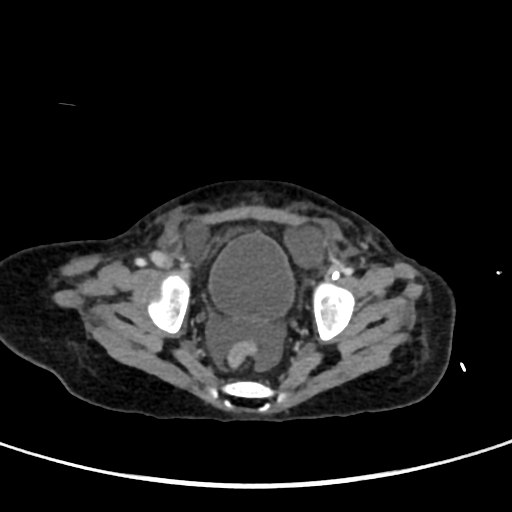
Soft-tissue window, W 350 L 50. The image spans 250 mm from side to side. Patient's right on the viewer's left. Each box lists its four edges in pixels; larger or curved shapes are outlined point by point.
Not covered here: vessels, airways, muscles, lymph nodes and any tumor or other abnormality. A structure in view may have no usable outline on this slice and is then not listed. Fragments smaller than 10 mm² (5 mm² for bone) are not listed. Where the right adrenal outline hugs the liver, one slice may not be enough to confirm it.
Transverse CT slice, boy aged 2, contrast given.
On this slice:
Large intestine at left=227, top=340, right=257, bottom=368. The urinary bladder is at outline (254, 232) (270, 237) (285, 254) (291, 269) (293, 300) (283, 314) (273, 319) (250, 319) (224, 313) (216, 306) (209, 290) (211, 269) (218, 255) (236, 238). The bones are at left=148, top=276, right=188, bottom=332; left=226, top=382, right=269, bottom=397; left=314, top=284, right=353, bottom=339. Skin surface: outline (248, 178) (291, 182) (342, 204) (376, 226) (403, 252) (432, 268) (447, 281) (457, 308) (451, 359) (440, 381) (428, 395) (415, 403) (388, 411) (287, 423) (159, 419) (93, 407) (73, 395) (46, 371) (1, 347) (1, 256) (50, 242) (106, 238) (122, 232) (157, 206) (193, 188).